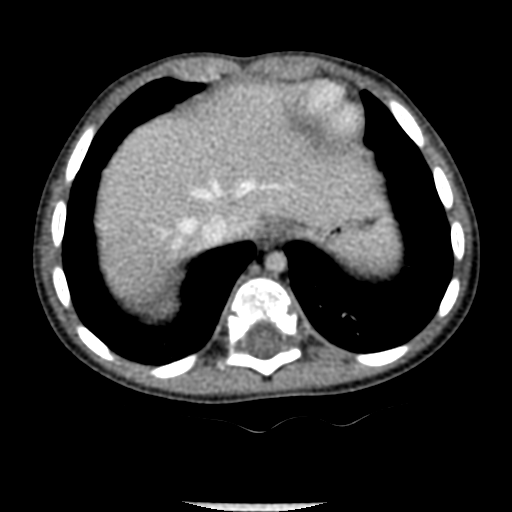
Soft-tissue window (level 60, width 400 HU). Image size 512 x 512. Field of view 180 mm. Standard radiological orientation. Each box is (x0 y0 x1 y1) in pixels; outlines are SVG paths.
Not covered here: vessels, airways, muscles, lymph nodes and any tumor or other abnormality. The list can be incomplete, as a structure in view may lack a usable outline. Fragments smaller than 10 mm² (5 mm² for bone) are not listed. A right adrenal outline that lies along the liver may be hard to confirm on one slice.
Axial CT image, girl, younger than 2 years, IV and oral contrast given.
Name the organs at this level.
Spinal canal, right lung, left lung, heart, esophagus, liver and spleen.
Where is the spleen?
Outline M385 220L397 227L402 245L401 259L392 268L379 273H362L349 267L334 253L333 243L339 233L378 224Z; 3.5 cm².
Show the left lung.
Outline M363 92L369 93L386 108L419 151L431 174L445 216L451 247L449 280L430 318L406 340L372 351L349 349L317 329L292 287L290 262L285 249L296 242L310 246L372 302L390 294L411 267L407 235L394 203L390 181L375 150L365 140Z; 20.2 cm².
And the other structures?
- Spinal canal: (245 326 282 356)
- Right lung: outline M163 78L200 87L133 126L116 144L99 171L90 219L95 269L103 290L121 316L146 333L153 345L150 358L144 360L137 350L129 356L123 355L84 323L74 304L64 270L63 242L72 187L94 138L111 115L133 94Z; outline M244 242L251 243L255 252L234 280L208 338L193 351H184L178 356L167 355L164 352L168 344L167 337L182 320L186 305L185 284L195 266L213 250Z; 17.4 cm²
- Heart: (303 82 362 139); 3.0 cm²
- Esophagus: (256 230 279 249)
- Liver: outline M248 82L266 83L281 91L303 125L318 138L326 142H352L366 148L384 181L385 211L375 217L337 223L323 235L274 222L264 223L247 238L206 247L188 255L180 300L170 314L140 317L129 312L105 279L98 248L95 217L106 166L127 136L139 126L167 114L202 92Z; 48.3 cm²
- Bones: (51 202 65 245); (53 268 69 305); (66 129 92 179); (78 327 112 359); (153 357 192 378); outline M293 349H297L299 351V356L291 361L281 364L268 374H264L249 366L233 365L227 362L228 358L232 354H247L257 359L268 360L280 353L288 352Z; outline M257 278L269 279L277 283L285 291L290 300L286 313L288 315L295 314L296 316L295 331L293 333H284L267 315L264 318H258L241 337L232 341L229 334L228 317L237 315L231 308L232 303L242 285Z; (359 346 406 366); (390 102 423 145); (434 168 452 207); (440 280 458 315); (451 222 464 257)
- Skin surface: outline M287 50L328 54L372 70L403 93L435 132L459 172L477 226V282L466 313L451 335L416 365L388 380L346 393L199 404L142 393L106 377L81 360L61 340L46 315L35 282L33 238L36 216L45 185L60 153L103 93L152 64L192 52L256 54Z